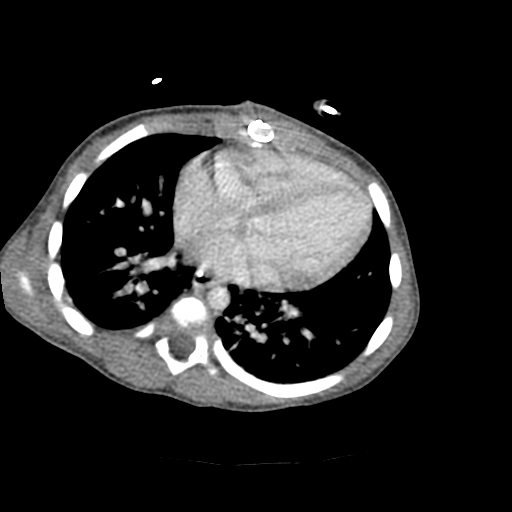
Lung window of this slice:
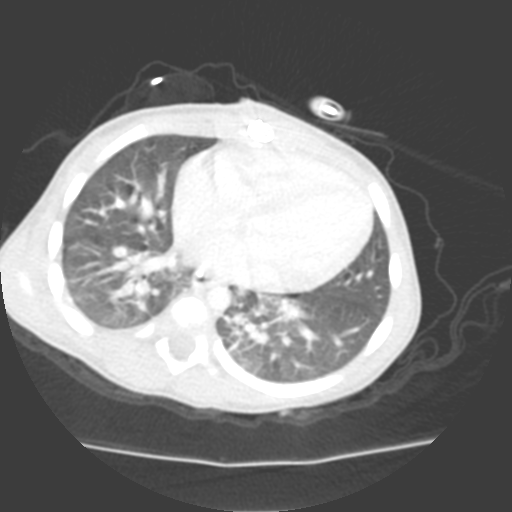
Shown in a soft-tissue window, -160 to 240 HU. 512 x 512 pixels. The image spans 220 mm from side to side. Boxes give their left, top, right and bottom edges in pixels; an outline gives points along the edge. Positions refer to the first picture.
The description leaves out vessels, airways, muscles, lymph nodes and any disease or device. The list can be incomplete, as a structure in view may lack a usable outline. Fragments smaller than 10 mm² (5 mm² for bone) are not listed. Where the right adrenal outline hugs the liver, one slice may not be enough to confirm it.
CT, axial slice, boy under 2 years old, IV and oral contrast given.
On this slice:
[{"structure": "right lung", "location": ["outline (164, 133) (214, 137) (217, 142) (190, 158) (179, 171) (171, 207) (173, 242) (170, 248) (155, 256) (146, 253) (130, 255) (124, 247) (114, 250) (119, 259) (114, 267) (126, 270) (128, 277) (117, 293) (142, 295) (149, 290) (143, 278) (145, 274) (164, 268) (175, 270) (179, 266) (193, 268) (190, 284) (150, 320) (128, 328) (105, 328) (84, 315) (66, 286) (61, 266) (64, 219) (88, 178) (108, 158) (132, 142) with a hole (144, 199) (152, 207) (148, 216) (142, 212)"]},
{"structure": "vertebral canal", "location": ["left=171, top=335, right=194, bottom=355"]},
{"structure": "heart", "location": ["outline (223, 148) (288, 152) (319, 160) (343, 171) (364, 190) (370, 201) (371, 222) (362, 245) (329, 277) (298, 290) (242, 285) (180, 253) (174, 243) (174, 206) (182, 173) (199, 155)"]},
{"structure": "esophagus", "location": ["left=193, top=271, right=218, bottom=289"]},
{"structure": "left lung", "location": ["outline (374, 213) (387, 236) (391, 293) (387, 309) (363, 349) (343, 367) (305, 381) (269, 381) (246, 370) (233, 358) (231, 349) (224, 346) (215, 327) (216, 320) (232, 300) (229, 287) (233, 285) (241, 291) (282, 294) (310, 290) (326, 282) (358, 254) (372, 230) with a hole (283, 299) (299, 310) (297, 317) (289, 320) (280, 317) (278, 307) with a hole (238, 314) (257, 326) (264, 324) (267, 340) (261, 344) (250, 338) (243, 327) (233, 321)"]},
{"structure": "bone", "location": ["left=48, top=222, right=61, bottom=257", "left=48, top=264, right=63, bottom=300", "left=62, top=307, right=92, bottom=334", "left=64, top=174, right=85, bottom=205", "outline (139, 125) (142, 125) (144, 127) (144, 129) (147, 132) (145, 135) (126, 143) (102, 159) (98, 158) (106, 147) (120, 136)", "outline (199, 336) (202, 336) (207, 344) (206, 362) (196, 362) (175, 374) (172, 373) (167, 362) (160, 355) (156, 344) (160, 340) (165, 338) (168, 347) (167, 353) (169, 356) (178, 362) (185, 363) (188, 361) (190, 355) (196, 348) (196, 338)", "left=172, top=297, right=205, bottom=325", "outline (218, 340) (227, 355) (237, 366) (246, 373) (264, 382) (278, 385) (291, 385) (312, 382) (330, 376) (339, 376) (340, 379) (329, 387) (313, 393) (294, 397) (272, 396) (241, 381) (225, 369) (214, 351) (214, 344)", "left=365, top=317, right=392, bottom=354", "left=369, top=183, right=389, bottom=225", "left=389, top=254, right=401, bottom=286"]},
{"structure": "body surface (skin)", "location": ["outline (243, 102) (271, 108) (350, 148) (377, 171) (395, 201) (409, 245) (419, 309) (410, 337) (377, 375) (348, 393) (306, 405) (250, 411) (195, 405) (168, 395) (127, 387) (80, 357) (47, 341) (9, 312) (0, 270) (1, 250) (37, 206) (69, 156) (93, 132) (118, 118) (143, 110) (187, 105) (231, 106)"]}]